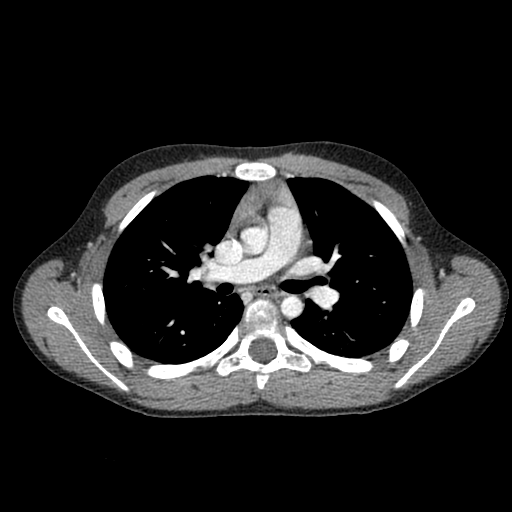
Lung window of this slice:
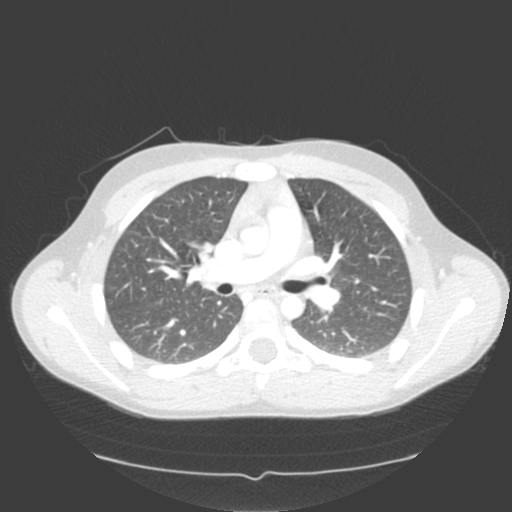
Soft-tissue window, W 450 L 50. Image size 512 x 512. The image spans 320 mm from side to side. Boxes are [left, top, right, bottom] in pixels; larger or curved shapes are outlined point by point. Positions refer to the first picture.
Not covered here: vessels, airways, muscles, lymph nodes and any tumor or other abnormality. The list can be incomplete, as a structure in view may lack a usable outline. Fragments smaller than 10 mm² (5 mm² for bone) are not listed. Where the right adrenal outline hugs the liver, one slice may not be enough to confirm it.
Transverse CT slice, 11 y, boy, IV and oral contrast given.
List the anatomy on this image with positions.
Spinal canal: [251, 341, 274, 362]. Right lung: outline 204,176 234,178 247,186 221,238 216,243 190,244 198,250 199,262 187,271 185,284 199,283 216,293 221,284 229,284 231,291 226,295 236,295 243,308 239,320 215,348 185,361 161,361 135,351 114,328 104,297 106,268 120,237 153,200 182,182 with a hole 160,238 174,250 175,256 159,242 with a hole 157,259 164,259 165,264 178,269 181,276 167,280 167,275 158,269 with a hole 173,317 176,319 175,323 170,328 165,328 164,326. Left lung: outline 317,278 322,278 323,281 312,283 302,291 296,293 287,291 283,287 283,284 287,280 298,280 302,282 308,282; outline 293,178 319,178 340,186 372,209 399,243 409,270 411,299 401,327 382,347 356,355 329,350 301,335 292,324 304,312 308,301 323,314 323,320 328,319 340,301 341,294 331,281 332,270 342,257 338,241 326,260 314,251 308,224 288,184. Heart at outline 270,206 290,207 299,214 310,243 310,268 299,277 250,285 216,280 211,264 217,244 248,226 260,224. Thymus at outline 272,178 278,178 286,185 297,208 291,204 278,202 264,203 237,223 227,234 234,212 249,189 257,183. Esophagus at [254, 284, 275, 297]. The skeleton is at outline 53,306 58,307 65,314 72,327 97,362 106,371 118,379 127,389 121,388 88,357 81,348 74,335 64,325 55,322 48,316 47,312; [92, 284, 104, 323]; outline 112,342 120,343 125,346 130,352 132,361 130,367 121,363 114,355 110,345; outline 150,192 154,192 150,200 123,228 120,229 120,224 128,212 145,195; outline 235,328 237,328 238,330 237,341 213,364 197,365 184,375 174,378 157,378 148,373 149,369 155,365 185,364 202,358 217,349 228,338; outline 274,320 277,322 275,331 284,339 286,347 295,354 303,354 304,352 288,340 285,329 287,326 319,350 344,358 362,359 369,362 371,367 365,372 346,372 325,361 316,362 305,353 304,355 310,363 307,371 281,367 267,374 267,380 262,388 258,387 256,376 265,374 259,370 239,368 225,375 221,375 217,371 220,362 235,353 246,336 252,334 258,326 271,324 with a hole 259,334 271,337 278,350 277,356 264,366 255,362 247,351 250,341; [236, 163, 275, 179]; [246, 300, 274, 322]; outline 374,202 380,203 393,214 403,230 403,235 401,239 377,210 374,205; [389, 339, 408, 361]; outline 465,298 471,298 474,301 475,305 473,309 469,313 458,318 452,323 433,353 404,383 396,387 395,385 397,382 410,368 429,353 435,345 447,321 452,316 460,302; [411, 289, 423, 326]. Outer skin contour: outline 305,141 343,143 388,161 408,178 442,226 486,256 500,271 510,289 501,325 490,344 468,367 402,403 367,413 324,417 156,417 126,409 63,379 32,352 14,318 13,299 17,283 30,264 72,226 98,185 116,166 145,150 172,144 271,146.